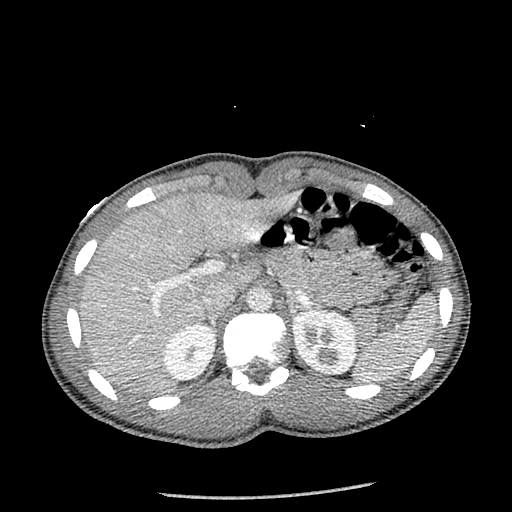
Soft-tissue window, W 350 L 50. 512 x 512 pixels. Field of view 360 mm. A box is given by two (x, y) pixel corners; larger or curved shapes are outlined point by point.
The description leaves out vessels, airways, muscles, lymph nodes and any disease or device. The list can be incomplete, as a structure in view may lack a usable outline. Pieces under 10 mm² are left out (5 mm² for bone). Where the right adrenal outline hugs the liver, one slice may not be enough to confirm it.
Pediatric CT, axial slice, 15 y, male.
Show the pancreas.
At (264, 249)-(308, 290); (350, 308)-(378, 343); 9.7 cm².
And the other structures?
- Spinal canal: (247, 362)-(269, 380)
- Liver: outline (297, 190) (299, 193) (291, 205) (270, 220) (253, 243) (225, 253) (235, 261) (258, 262) (261, 266) (255, 279) (241, 290) (223, 280) (206, 285) (200, 294) (202, 314) (195, 321) (177, 328) (166, 339) (160, 360) (166, 374) (177, 382) (172, 389) (158, 394) (137, 394) (118, 387) (101, 373) (86, 345) (81, 298) (96, 252) (120, 223) (154, 202) (183, 193) (208, 192) (231, 198) (266, 199); 115.4 cm²
- Spleen: outline (426, 292) (432, 292) (435, 296) (436, 315) (421, 353) (405, 368) (384, 379) (371, 382) (352, 379) (351, 372) (362, 348) (374, 338) (397, 327); 18.5 cm²
- Stomach: (287, 213)-(316, 248); 4.4 cm²
- Duodenum: (258, 219)-(286, 248); 3.2 cm²
- Small intestine: outline (320, 248) (337, 252) (369, 250) (396, 271) (397, 283) (384, 299) (357, 305) (349, 310) (320, 305) (307, 294) (311, 282) (298, 255) (299, 251); 22.9 cm²
- Large intestine: outline (307, 186) (333, 188) (389, 210) (409, 227) (423, 246) (428, 259) (425, 274) (403, 316) (391, 327) (381, 326) (380, 315) (384, 303) (400, 285) (400, 272) (372, 249) (341, 249) (326, 245) (320, 237) (316, 220) (297, 208) (301, 193); 35.7 cm²
- Right adrenal gland: (200, 313)-(217, 331)
- Left adrenal gland: (286, 300)-(308, 318)
- Right kidney: (163, 324)-(215, 380); 11.4 cm²
- Left kidney: outline (314, 309) (338, 312) (347, 317) (353, 325) (356, 339) (355, 356) (351, 366) (344, 373) (337, 375) (321, 373) (309, 366) (296, 349) (292, 322) (299, 313); 17.1 cm²
- Bones: (67, 310)-(80, 346); outline (90, 241) (93, 241) (95, 243) (95, 250) (83, 269) (77, 272) (74, 267) (76, 257) (79, 251); outline (90, 370) (96, 371) (109, 383) (115, 394) (114, 399) (103, 394) (91, 382) (88, 374); (128, 188)-(154, 206); (150, 396)-(179, 409); outline (252, 313) (275, 314) (284, 325) (281, 335) (271, 345) (270, 352) (273, 358) (255, 355) (242, 367) (242, 373) (249, 382) (258, 386) (267, 383) (275, 369) (283, 367) (287, 370) (286, 379) (263, 395) (240, 390) (232, 383) (232, 373) (235, 367) (227, 363) (227, 355) (224, 350) (224, 333) (230, 321) (241, 314); (346, 384)-(379, 399); (363, 184)-(391, 204); outline (428, 349) (431, 349) (433, 351) (433, 359) (420, 375) (412, 379) (410, 377) (416, 361); (422, 234)-(441, 258); (439, 288)-(452, 325)
- Skin surface: outline (293, 150) (328, 154) (382, 174) (423, 203) (448, 232) (467, 281) (470, 316) (462, 351) (444, 381) (408, 411) (370, 429) (337, 437) (300, 437) (268, 431) (223, 449) (201, 449) (140, 437) (83, 411) (64, 392) (48, 365) (42, 343) (42, 311) (62, 255) (87, 212) (131, 180) (185, 158) (211, 152) (261, 157)